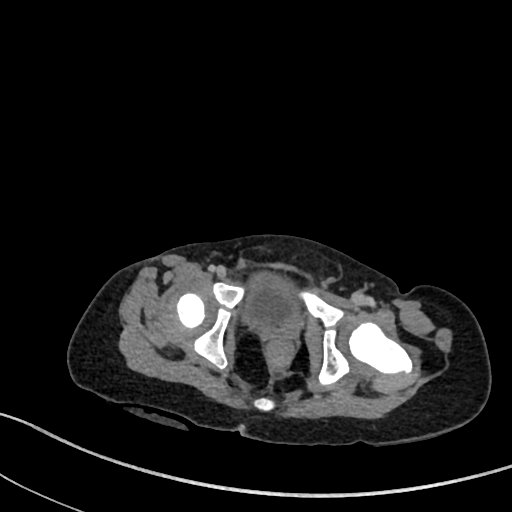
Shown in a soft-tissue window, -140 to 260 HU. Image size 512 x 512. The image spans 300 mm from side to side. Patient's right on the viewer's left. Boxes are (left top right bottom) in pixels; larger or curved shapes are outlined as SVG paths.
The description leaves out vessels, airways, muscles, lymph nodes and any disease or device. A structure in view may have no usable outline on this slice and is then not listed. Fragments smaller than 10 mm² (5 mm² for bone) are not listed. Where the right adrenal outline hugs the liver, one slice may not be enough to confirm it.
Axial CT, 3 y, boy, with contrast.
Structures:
[{"structure": "right femoral head", "location": ["(177 293 204 326)"], "area": "about 2.5 cm² on this slice"},
{"structure": "urinary bladder", "location": ["outline M261 271L275 273L295 287L299 321L294 331L286 334H275L255 329L244 323L242 313L250 280L256 272Z"], "area": "about 10.0 cm² on this slice"},
{"structure": "rectum", "location": ["(264 340 295 370)"], "area": "about 2.6 cm² on this slice"},
{"structure": "left proximal femur", "location": ["(348 322 412 373)"], "area": "about 7.3 cm² on this slice"},
{"structure": "other bones", "location": ["outline M221 309H225L229 313V317L223 331L221 342L225 358V365L223 367L218 366L201 355L197 352L194 347L196 340L214 326L218 317V312Z", "(214 284 243 308)", "(258 400 271 409)", "outline M305 293L318 297L342 313V315L330 328L335 333L333 340L334 345L347 362L348 370L331 383H322L319 379V374L324 363V336L329 328L321 318L314 316L310 312L303 297Z"]},
{"structure": "outer skin contour", "location": ["outline M281 234L311 238L334 246L388 277L403 295L413 287L434 286L462 301L481 328L491 369L489 395L477 415L453 431L410 443L285 445L207 429L180 414L153 406L103 400L73 380L67 363L70 339L92 299L116 272L193 242L215 243L252 235Z"]}]